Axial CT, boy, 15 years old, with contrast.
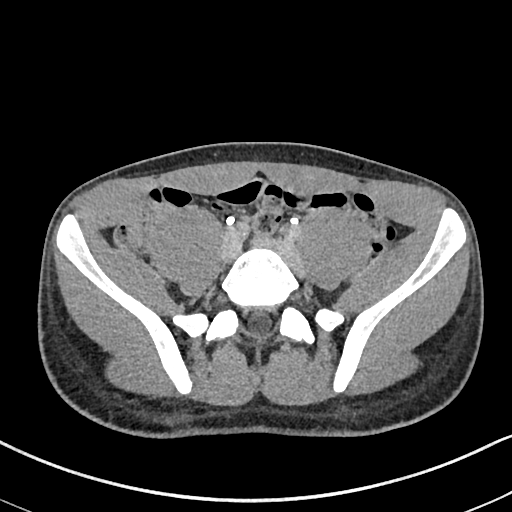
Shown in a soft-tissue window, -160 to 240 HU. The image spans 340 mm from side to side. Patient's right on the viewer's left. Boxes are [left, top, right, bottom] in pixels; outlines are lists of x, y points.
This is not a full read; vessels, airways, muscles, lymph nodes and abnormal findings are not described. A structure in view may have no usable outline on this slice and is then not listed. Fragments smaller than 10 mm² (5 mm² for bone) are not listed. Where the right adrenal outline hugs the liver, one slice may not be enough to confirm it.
On this slice:
[{"structure": "large intestine", "location": ["outline 156,185 170,185 183,188 191,193 192,199 185,206 165,205 161,208 157,223 150,231 149,246 144,253 135,254 120,248 113,238 114,230 122,222 137,221 140,219 148,191", "[210, 201, 225, 212]", "[252, 183, 282, 236]", "outline 355,191 361,191 371,196 379,204 384,216 396,230 395,238 389,247 377,255 372,254 370,251 370,227 352,201 351,195"]},
{"structure": "small intestine", "location": ["outline 256,177 263,178 267,182 263,185 259,197 252,203 246,205 234,205 219,201 214,197 219,192 240,186 251,181", "[283, 188, 349, 211]"]},
{"structure": "skeleton", "location": ["outline 68,215 76,220 89,252 100,269 121,290 151,310 167,327 191,382 188,392 180,392 164,369 156,346 144,324 83,274 60,250 56,237 60,224", "[173, 310, 237, 340]", "outline 253,249 271,250 277,254 297,282 297,286 279,303 241,305 233,301 222,286 236,260", "[280, 308, 313, 342]", "[316, 310, 343, 330]", "outline 448,208 461,220 465,230 465,240 436,273 379,320 363,347 357,367 347,385 342,391 336,391 334,389 336,371 344,343 354,321 363,311 397,289 417,269 432,244 442,214"]},
{"structure": "outer skin contour", "location": ["outline 223,142 297,142 332,148 428,178 461,202 471,218 479,246 483,325 471,373 447,405 415,423 356,437 234,433 156,439 102,426 77,412 57,393 42,364 37,331 42,250 48,225 57,207 78,186 115,168 186,148"]}]